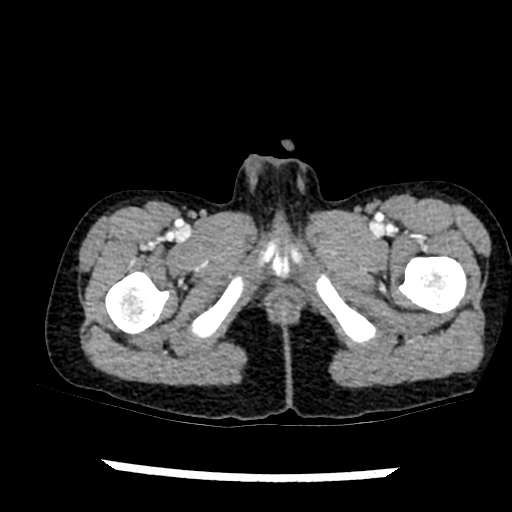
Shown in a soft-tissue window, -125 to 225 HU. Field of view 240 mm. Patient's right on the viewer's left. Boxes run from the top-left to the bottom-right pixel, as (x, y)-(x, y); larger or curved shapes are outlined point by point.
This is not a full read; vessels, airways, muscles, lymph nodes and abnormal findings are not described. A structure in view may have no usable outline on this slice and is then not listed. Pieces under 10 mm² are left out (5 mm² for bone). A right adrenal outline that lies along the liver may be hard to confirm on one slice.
Transverse CT slice, male aged 6, IV contrast given.
Structures:
- Gonad: (245, 154)-(261, 189)
- Upper right femur: outline (135, 272) (143, 272) (157, 290) (166, 290) (169, 293) (158, 318) (145, 329) (137, 333) (129, 333) (112, 321) (106, 310) (105, 298) (115, 283); area 5.9 cm²
- Upper left femur: outline (416, 257) (449, 257) (460, 265) (465, 274) (466, 285) (463, 296) (454, 307) (443, 312) (431, 311) (414, 303) (401, 291) (400, 286) (405, 279) (406, 266) (411, 259); area 6.4 cm²
- Remaining bones: outline (238, 277) (240, 278) (242, 283) (242, 288) (239, 296) (216, 329) (207, 336) (200, 336) (194, 332) (192, 330) (192, 325) (194, 321) (200, 315) (211, 308) (219, 300) (231, 282); outline (322, 276) (328, 279) (338, 295) (348, 307) (363, 316) (374, 327) (375, 331) (371, 337) (363, 341) (355, 341) (344, 331) (337, 318) (322, 299) (317, 290) (317, 282)
- Body surface (skin): outline (251, 152) (285, 154) (301, 160) (313, 171) (323, 189) (335, 197) (386, 184) (433, 180) (460, 186) (485, 204) (510, 239) (510, 301) (487, 362) (469, 390) (457, 397) (414, 409) (349, 419) (280, 415) (257, 420) (219, 420) (185, 417) (127, 403) (77, 387) (60, 375) (46, 346) (46, 312) (62, 254) (86, 212) (107, 196) (136, 189) (178, 191) (210, 200) (221, 199) (231, 190) (242, 161)